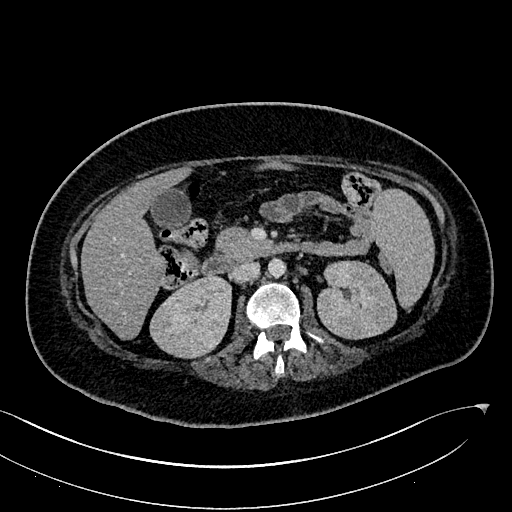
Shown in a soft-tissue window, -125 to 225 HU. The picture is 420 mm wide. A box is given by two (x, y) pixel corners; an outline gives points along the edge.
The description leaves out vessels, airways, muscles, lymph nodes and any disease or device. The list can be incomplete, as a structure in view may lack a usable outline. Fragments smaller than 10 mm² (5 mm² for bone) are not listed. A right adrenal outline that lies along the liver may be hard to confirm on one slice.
CT, axial slice, male, 15 years old, contrast given.
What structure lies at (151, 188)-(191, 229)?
Gallbladder.
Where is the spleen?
Outline (383, 189) (402, 190) (415, 200) (425, 215) (433, 241) (434, 261) (431, 275) (420, 296) (407, 310) (397, 298) (393, 267) (376, 244) (372, 232) (374, 199).
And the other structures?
- Liver: outline (184, 167) (192, 171) (177, 183) (157, 192) (142, 215) (149, 226) (159, 260) (160, 279) (138, 333) (126, 340) (115, 333) (88, 302) (81, 269) (86, 234) (98, 213) (119, 193) (151, 176); (256, 162)-(296, 169)
- Right kidney: outline (205, 276) (220, 276) (231, 285) (227, 329) (217, 346) (204, 355) (195, 358) (170, 355) (152, 339) (149, 332) (151, 318) (157, 308) (176, 290)
- Large intestine: outline (197, 217) (204, 219) (208, 224) (206, 243) (193, 251) (194, 255) (201, 262) (199, 267) (200, 273) (192, 280) (174, 289) (166, 289) (160, 284) (162, 266) (158, 247) (164, 243) (159, 238) (160, 231) (163, 228) (177, 230) (192, 218); (342, 171)-(381, 211); (378, 252)-(392, 275)
- Small intestine: (187, 179)-(201, 200); outline (302, 190) (318, 191) (342, 203) (347, 202) (357, 210) (371, 212) (370, 229) (373, 243) (367, 252) (363, 255) (322, 256) (301, 250) (300, 242) (304, 240) (316, 242) (326, 239) (334, 242) (350, 240) (353, 235) (349, 227) (353, 221) (344, 215) (310, 207) (297, 213) (290, 222) (277, 223) (264, 218) (258, 212) (261, 203) (275, 200) (285, 193)
- Duodenum: (201, 253)-(246, 275); outline (282, 241) (296, 242) (299, 244) (300, 248) (298, 251) (287, 251) (268, 256) (266, 255) (266, 253) (272, 246)
- Pancreas: (215, 226)-(273, 260)
- Spinal canal: (266, 324)-(290, 340)
- Left kidney: outline (341, 260) (363, 262) (385, 280) (397, 311) (394, 324) (386, 331) (351, 339) (332, 332) (320, 320) (317, 299) (323, 289) (330, 287) (324, 271) (329, 264)
- Bones: outline (268, 284) (285, 286) (294, 295) (299, 310) (299, 335) (305, 345) (305, 351) (294, 347) (284, 349) (284, 344) (290, 338) (292, 330) (289, 324) (274, 323) (261, 328) (248, 316) (247, 306) (250, 299) (262, 286); outline (262, 332) (265, 334) (266, 339) (268, 341) (273, 342) (273, 350) (267, 351) (257, 358) (255, 358) (254, 350) (258, 340) (258, 336); (276, 356)-(283, 372); (311, 334)-(320, 340)
- Skin surface: outline (233, 102) (295, 102) (358, 114) (410, 136) (453, 170) (479, 210) (493, 264) (491, 313) (483, 336) (473, 351) (452, 365) (334, 411) (291, 421) (222, 429) (157, 421) (101, 403) (66, 385) (47, 369) (28, 332) (26, 273) (36, 227) (54, 192) (89, 154) (128, 128) (177, 110)